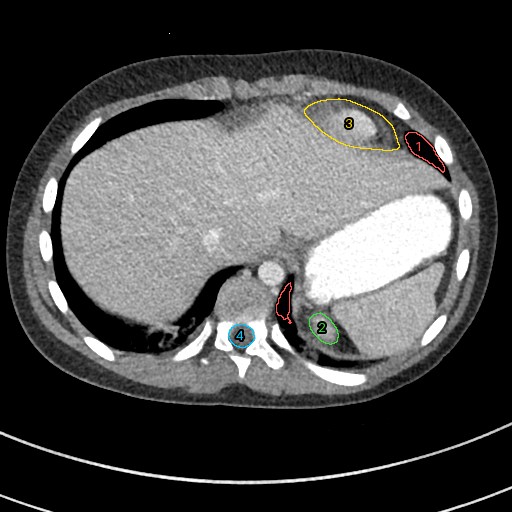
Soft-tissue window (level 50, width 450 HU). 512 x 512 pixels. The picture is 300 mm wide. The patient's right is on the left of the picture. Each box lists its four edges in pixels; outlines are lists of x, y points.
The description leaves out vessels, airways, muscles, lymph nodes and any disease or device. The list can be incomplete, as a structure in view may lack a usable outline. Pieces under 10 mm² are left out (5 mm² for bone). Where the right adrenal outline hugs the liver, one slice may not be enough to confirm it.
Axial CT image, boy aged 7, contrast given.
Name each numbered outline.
1: left lung
2: left kidney
3: heart
4: spinal canal
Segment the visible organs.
| Structure | Location |
|---|---|
| Right lung | outline (60, 193) (59, 244) (65, 268) (83, 295) (98, 310) (122, 324) (131, 332) (128, 335) (129, 343) (126, 349) (111, 345) (92, 332) (74, 312) (58, 282) (54, 263) (54, 246) (52, 243) (52, 216); outline (158, 100) (212, 100) (220, 103) (221, 108) (201, 117) (167, 119) (136, 127) (107, 139) (99, 146) (76, 158) (85, 144) (103, 124) (123, 112); outline (222, 272) (227, 272) (227, 276) (222, 281) (215, 294) (215, 300) (213, 302) (211, 309) (206, 315) (204, 315) (200, 319) (194, 313) (198, 302) (200, 298) (202, 298) (206, 294) (206, 289) (212, 279) |
| Liver | outline (276, 102) (291, 105) (316, 130) (340, 146) (374, 152) (407, 152) (436, 170) (449, 185) (394, 195) (306, 239) (280, 233) (264, 256) (214, 272) (185, 313) (166, 325) (145, 326) (124, 321) (93, 303) (70, 272) (61, 244) (62, 196) (74, 166) (103, 144) (140, 128) (202, 118) (239, 126) |
| Spinal canal | outline (237, 324) (244, 324) (250, 327) (253, 331) (254, 339) (249, 345) (245, 347) (239, 347) (234, 345) (228, 337) (228, 333) (231, 327) |
| Esophagus | outline (283, 235) (291, 236) (300, 243) (298, 252) (291, 258) (282, 257) (275, 253) (273, 250) (274, 242) (280, 236) |
| Left lung | outline (290, 282) (291, 289) (289, 292) (289, 312) (287, 315) (291, 322) (289, 323) (289, 320) (287, 318) (283, 319) (280, 315) (277, 314) (276, 304) (278, 302) (278, 298) (281, 292) (285, 286); outline (408, 132) (416, 132) (421, 135) (433, 147) (435, 153) (444, 166) (443, 172) (411, 151) (405, 139) (405, 135) |
| Stomach | outline (413, 192) (435, 192) (448, 203) (453, 216) (453, 234) (447, 249) (400, 279) (373, 291) (323, 306) (310, 302) (301, 269) (295, 260) (302, 245) (381, 204) |
| Left adrenal gland | left=296, top=282, right=313, bottom=313 |
| Heart | outline (338, 98) (350, 100) (382, 115) (392, 125) (399, 147) (392, 150) (382, 150) (345, 145) (322, 132) (304, 113) (304, 109) (314, 102) |
| Left kidney | outline (320, 312) (328, 317) (337, 329) (338, 337) (337, 341) (334, 343) (329, 344) (321, 341) (310, 329) (309, 318) (313, 314) |
| Spleen | outline (435, 262) (442, 262) (445, 270) (434, 293) (435, 314) (424, 331) (409, 345) (395, 352) (375, 357) (363, 355) (332, 315) (332, 307) (379, 291) |
| Bones | outline (43, 231) (45, 231) (48, 234) (51, 242) (51, 256) (48, 260) (45, 260) (42, 257) (39, 247) (39, 236); outline (52, 178) (55, 180) (57, 186) (55, 199) (50, 210) (46, 211) (43, 207) (43, 195) (48, 182); outline (51, 281) (56, 283) (65, 299) (67, 309) (64, 312) (57, 306) (50, 293) (48, 285); outline (97, 118) (99, 118) (100, 121) (94, 131) (76, 151) (72, 152) (71, 148) (75, 139) (91, 122); outline (85, 337) (91, 337) (101, 342) (111, 351) (114, 358) (112, 360) (108, 360) (97, 354) (85, 342); outline (207, 322) (210, 326) (210, 332) (203, 341) (200, 349) (195, 354) (185, 359) (175, 360) (175, 356) (201, 334); outline (223, 321) (233, 322) (232, 326) (228, 331) (227, 337) (232, 348) (228, 351) (219, 349) (215, 345) (217, 327) (218, 324); left=230, top=355, right=250, bottom=377; outline (262, 318) (267, 330) (265, 341) (283, 362) (282, 365) (276, 369) (270, 367) (260, 356) (255, 354) (251, 355) (246, 352) (248, 346) (255, 339) (254, 331) (247, 323) (249, 321) (260, 320); left=272, top=324, right=291, bottom=350; outline (308, 363) (335, 371) (360, 374) (363, 375) (365, 379) (363, 382) (356, 385) (336, 384) (325, 380) (317, 375) (308, 367); left=394, top=103, right=409, bottom=119; outline (443, 315) (445, 316) (445, 322) (443, 326) (430, 341) (423, 345) (421, 342) (423, 335) (428, 328) (440, 316); outline (438, 136) (446, 142) (451, 152) (452, 160) (449, 163) (444, 161) (436, 151) (435, 141); left=456, top=250, right=469, bottom=279; outline (462, 190) (465, 190) (468, 193) (471, 201) (471, 213) (467, 219) (465, 219) (461, 215) (459, 209) (459, 196) |
| Skin surface | outline (300, 49) (362, 54) (410, 72) (454, 110) (479, 147) (495, 192) (497, 237) (483, 299) (458, 342) (433, 368) (398, 389) (360, 403) (313, 409) (189, 405) (141, 399) (92, 385) (51, 363) (30, 341) (16, 315) (6, 273) (6, 229) (20, 169) (53, 116) (93, 80) (142, 60) (184, 54) (256, 54) |